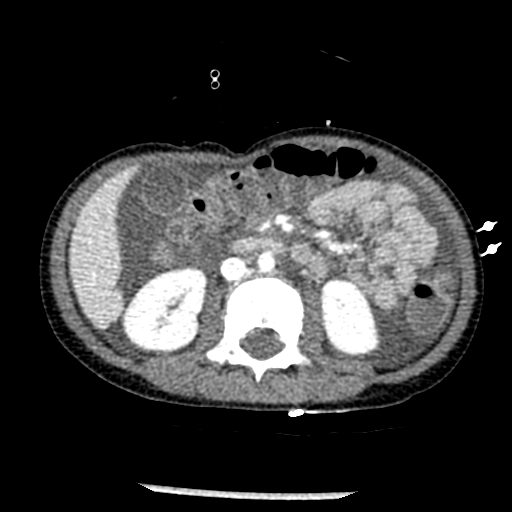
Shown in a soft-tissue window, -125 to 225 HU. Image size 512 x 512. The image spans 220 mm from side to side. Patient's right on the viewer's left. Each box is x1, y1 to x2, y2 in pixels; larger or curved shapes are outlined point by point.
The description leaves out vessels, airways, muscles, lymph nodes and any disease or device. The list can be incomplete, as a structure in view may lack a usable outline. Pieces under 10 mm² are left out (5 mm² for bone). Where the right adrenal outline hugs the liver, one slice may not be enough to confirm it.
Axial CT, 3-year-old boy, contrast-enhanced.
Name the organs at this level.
Liver, gallbladder, duodenum, small intestine, large intestine, right kidney and left kidney.
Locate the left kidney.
Outline [336, 279, 344, 280, 355, 286, 369, 306, 377, 330, 378, 342, 377, 346, 368, 353, 355, 355, 343, 352, 337, 349, 328, 338, 322, 315, 321, 292, 326, 282].
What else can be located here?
- Liver: outline [135, 164, 139, 166, 118, 197, 115, 207, 120, 257, 116, 287, 123, 297, 124, 306, 106, 328, 100, 329, 90, 323, 76, 296, 69, 270, 70, 241, 76, 220, 94, 191, 116, 172]
- Gallbladder: x1=142 y1=163 x2=188 y2=215
- Duodenum: x1=230 y1=237 x2=284 y2=253
- Small intestine: outline [297, 242, 304, 242, 315, 255, 321, 256, 327, 262, 329, 265, 329, 273, 327, 276, 323, 278, 317, 277, 304, 264, 292, 258, 290, 246]; outline [359, 180, 397, 182, 410, 189, 418, 195, 417, 210, 437, 230, 438, 244, 433, 262, 426, 269, 416, 270, 417, 276, 407, 296, 402, 297, 393, 309, 376, 305, 347, 275, 348, 262, 359, 257, 371, 261, 377, 247, 362, 233, 360, 219, 352, 214, 344, 224, 322, 226, 316, 224, 308, 213, 308, 204, 313, 197]
- Large intestine: outline [283, 142, 300, 142, 313, 147, 352, 146, 373, 154, 378, 165, 369, 176, 325, 189, 301, 205, 278, 213, 261, 212, 252, 217, 241, 217, 211, 230, 196, 226, 185, 241, 172, 245, 174, 256, 167, 266, 157, 267, 152, 263, 152, 245, 164, 237, 170, 221, 185, 213, 192, 191, 210, 176, 228, 168, 239, 168]; outline [450, 258, 457, 260, 458, 286, 445, 320, 432, 332, 418, 331, 406, 320, 406, 311, 413, 287, 421, 277, 436, 270]
- Right kidney: outline [179, 268, 197, 269, 205, 277, 205, 290, 201, 308, 196, 315, 197, 330, 194, 337, 186, 345, 174, 350, 152, 350, 136, 345, 127, 337, 123, 328, 124, 314, 130, 301, 148, 281]
- Skeleton: outline [259, 277, 276, 278, 297, 292, 303, 316, 296, 347, 306, 360, 291, 363, 285, 368, 269, 367, 258, 380, 250, 366, 233, 364, 227, 359, 220, 362, 209, 358, 207, 353, 224, 337, 224, 317, 230, 295, 242, 282] with a hole [255, 326, 273, 328, 286, 346, 266, 360, 250, 357, 238, 341]
- Outer skin contour: outline [315, 126, 338, 127, 372, 136, 413, 155, 447, 184, 476, 225, 483, 255, 481, 312, 467, 349, 444, 378, 414, 397, 385, 408, 293, 415, 194, 407, 147, 399, 100, 378, 66, 350, 46, 317, 39, 284, 39, 257, 44, 230, 56, 202, 85, 168, 113, 151, 140, 143, 212, 141, 243, 148]